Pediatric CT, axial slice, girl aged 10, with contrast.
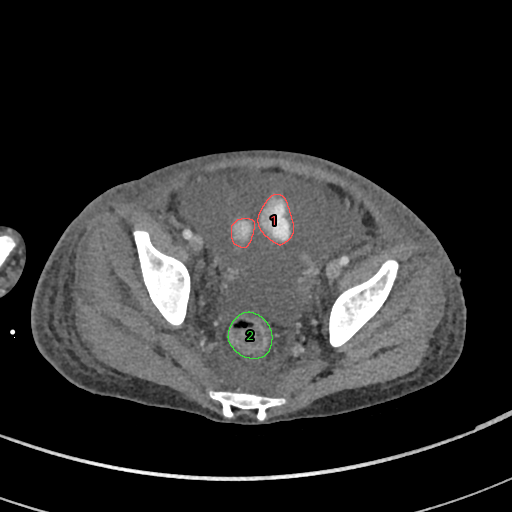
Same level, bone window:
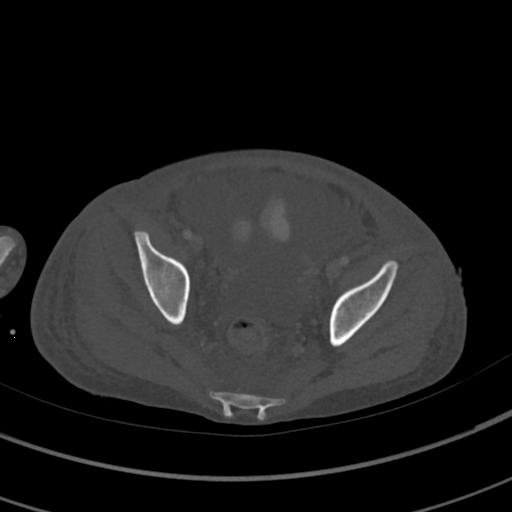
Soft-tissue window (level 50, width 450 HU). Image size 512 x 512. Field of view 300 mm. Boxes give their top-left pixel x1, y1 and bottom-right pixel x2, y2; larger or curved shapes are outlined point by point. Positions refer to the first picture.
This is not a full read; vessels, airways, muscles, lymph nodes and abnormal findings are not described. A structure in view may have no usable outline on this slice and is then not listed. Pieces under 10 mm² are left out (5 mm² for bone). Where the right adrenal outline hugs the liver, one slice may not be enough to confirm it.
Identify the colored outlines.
1: small intestine
2: rectum
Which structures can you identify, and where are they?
Small intestine: x1=231 y1=218 x2=254 y2=247; x1=257 y1=194 x2=293 y2=245
Rectum: x1=227 y1=311 x2=272 y2=358
Gonad (ovary): x1=223 y1=268 x2=238 y2=280
Bones: x1=0 y1=236 x2=14 y2=264; outline [136, 231, 147, 232, 151, 244, 158, 251, 181, 262, 187, 270, 190, 289, 186, 312, 182, 322, 177, 325, 170, 323, 162, 315, 149, 295, 143, 279, 134, 237]; outline [210, 392, 249, 394, 258, 396, 263, 399, 283, 399, 284, 401, 278, 405, 267, 407, 264, 410, 265, 416, 263, 419, 259, 419, 257, 417, 259, 410, 257, 407, 242, 408, 237, 405, 230, 404, 229, 408, 232, 415, 228, 417, 223, 413, 222, 403, 219, 400, 214, 399, 210, 395]; outline [388, 260, 395, 261, 398, 266, 391, 288, 383, 303, 348, 340, 340, 346, 333, 346, 329, 340, 329, 318, 336, 300, 345, 291, 375, 275]
Skin surface: x1=0 y1=226 x2=25 y2=295; outline [231, 150, 282, 150, 329, 160, 390, 193, 428, 227, 455, 267, 465, 301, 463, 346, 457, 360, 442, 378, 404, 397, 350, 413, 268, 425, 237, 425, 177, 409, 92, 393, 69, 381, 50, 364, 32, 335, 31, 306, 40, 272, 68, 226, 95, 198, 114, 186, 181, 160]